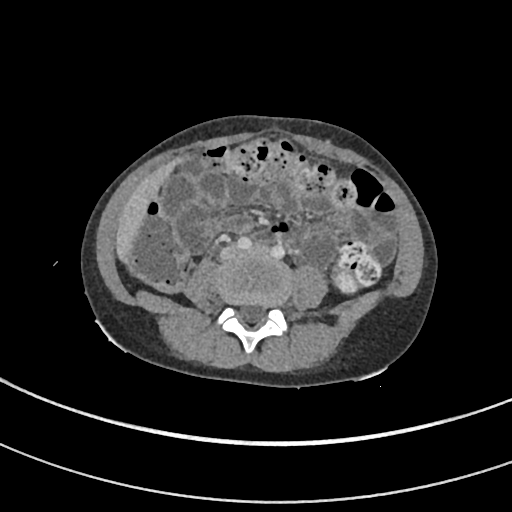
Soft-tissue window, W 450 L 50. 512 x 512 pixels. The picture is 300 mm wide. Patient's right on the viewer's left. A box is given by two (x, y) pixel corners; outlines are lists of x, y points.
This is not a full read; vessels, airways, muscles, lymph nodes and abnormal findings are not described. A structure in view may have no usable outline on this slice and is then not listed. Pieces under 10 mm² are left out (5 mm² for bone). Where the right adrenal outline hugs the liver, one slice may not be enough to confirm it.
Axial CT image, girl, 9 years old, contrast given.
Anatomy:
| Organ or tissue | Where |
|---|---|
| Liver | outline (173, 161) (175, 161) (175, 163) (163, 176) (149, 198) (143, 211) (141, 221) (133, 234) (126, 252) (124, 255) (120, 256) (116, 250) (116, 234) (123, 209) (129, 197) (145, 178) (162, 166) |
| Small intestine | outline (193, 151) (199, 153) (198, 157) (205, 166) (218, 174) (232, 174) (245, 183) (282, 185) (295, 197) (319, 195) (340, 211) (349, 211) (358, 201) (358, 187) (349, 174) (350, 170) (361, 167) (369, 171) (386, 187) (396, 206) (398, 237) (394, 258) (383, 265) (362, 239) (352, 236) (339, 245) (329, 267) (319, 268) (299, 260) (293, 247) (284, 239) (228, 231) (220, 232) (205, 253) (191, 254) (178, 239) (173, 220) (165, 215) (162, 196) (167, 176) (182, 156) |
| Large intestine | outline (161, 184) (163, 186) (159, 197) (159, 210) (167, 220) (171, 221) (175, 239) (190, 260) (183, 288) (176, 293) (165, 293) (153, 289) (134, 275) (124, 263) (124, 258) (144, 219) (148, 205); outline (262, 136) (273, 141) (284, 136) (299, 152) (306, 154) (313, 164) (324, 161) (331, 165) (341, 178) (354, 185) (354, 203) (341, 209) (317, 191) (294, 195) (283, 183) (244, 181) (234, 172) (214, 170) (200, 156) (206, 148); outline (351, 239) (357, 239) (365, 244) (369, 254) (381, 267) (382, 273) (380, 279) (373, 285) (363, 287) (352, 294) (346, 294) (335, 287) (330, 280) (330, 275) (342, 245) |
| Skeleton | outline (227, 308) (233, 310) (234, 313) (231, 317) (234, 317) (246, 331) (257, 331) (269, 319) (268, 314) (275, 309) (281, 312) (286, 324) (286, 328) (282, 331) (280, 335) (268, 335) (261, 338) (255, 344) (253, 349) (247, 352) (240, 338) (234, 332) (225, 330) (222, 327) (223, 323) (219, 323) (218, 321) (221, 314) |
| Outer skin contour | outline (237, 115) (320, 121) (356, 134) (393, 166) (423, 210) (433, 234) (437, 256) (433, 293) (414, 340) (381, 372) (366, 379) (309, 387) (266, 387) (197, 377) (128, 353) (114, 344) (100, 328) (84, 290) (80, 266) (84, 232) (98, 200) (127, 167) (160, 142) (196, 124) |